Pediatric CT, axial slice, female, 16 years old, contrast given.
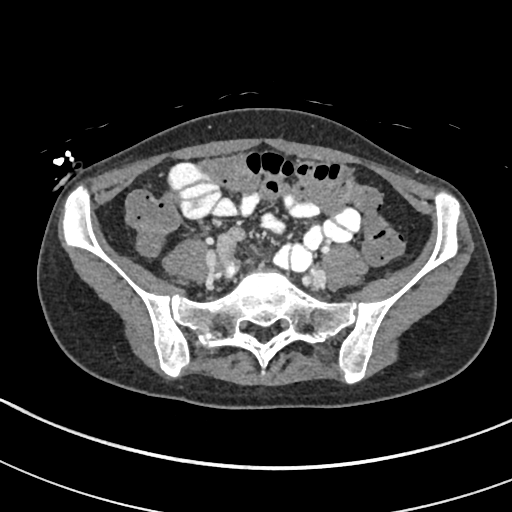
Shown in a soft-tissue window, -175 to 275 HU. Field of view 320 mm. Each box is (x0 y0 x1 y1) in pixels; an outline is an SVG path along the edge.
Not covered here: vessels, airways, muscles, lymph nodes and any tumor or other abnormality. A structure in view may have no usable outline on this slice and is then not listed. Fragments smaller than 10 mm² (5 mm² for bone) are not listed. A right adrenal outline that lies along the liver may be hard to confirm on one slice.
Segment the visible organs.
Small intestine: outline M178 162L195 163L219 188L222 195L229 198L236 206L240 204L242 193H257L260 200L254 212L249 217L214 216L211 214L197 220L184 217L174 193L167 183L169 169Z; outline M234 225H237L242 228L246 233V237L236 244L233 251V257L237 260H240L241 265L232 277L227 278L224 275L220 266L216 244L218 236L222 232Z; outline M267 211L273 213L286 225L285 231L282 234L280 235L274 233L260 226V218Z; outline M346 206L357 208L361 214V225L353 238L349 241L339 242L326 237L321 247L313 253L310 265L303 272L282 269L272 262L273 256L284 243L289 241L300 242L304 233L311 226L322 223Z; outline M283 195L295 196L300 201L305 200L315 202L319 205L321 210L318 214L313 216L292 217L289 215L284 206L281 198Z; 29.8 cm²
Large intestine: outline M136 188L148 190L157 200L169 190L182 218V223L167 234V239L161 252L153 258L145 257L137 252L135 243L138 233L133 227L127 225L124 220L125 199Z; outline M256 150H273L299 162L350 165L359 182L385 195L386 200L378 212L405 236L408 242L405 251L382 265H370L360 247L363 214L350 202L336 213L327 215L316 201L300 199L291 193L266 200L257 190L228 191L199 165L201 161Z; 44.5 cm²
Bones: outline M80 186L89 197L90 223L102 251L138 287L170 299L176 294L192 302H212L230 294L245 277L259 272L278 273L305 294L327 304L350 305L354 302L357 305L387 299L410 281L430 258L437 238L435 199L441 193L452 197L459 205L457 248L454 255L426 272L388 308L375 333L364 375L357 381L348 382L340 366V350L354 329L355 320L323 341H290L265 366L244 347L202 343L196 329L175 320L187 344L188 361L176 376H171L160 367L151 318L139 294L105 260L66 241L63 227L66 200Z with a hole M281 317L288 320L289 328L265 344L242 334L237 327L243 319L268 325Z
Skin surface: outline M233 108H293L324 116L444 180L465 199L489 253L497 306L485 344L462 371L422 391L353 407L214 409L151 397L111 385L87 373L62 350L48 327L36 285L40 247L59 191L80 171L163 130Z